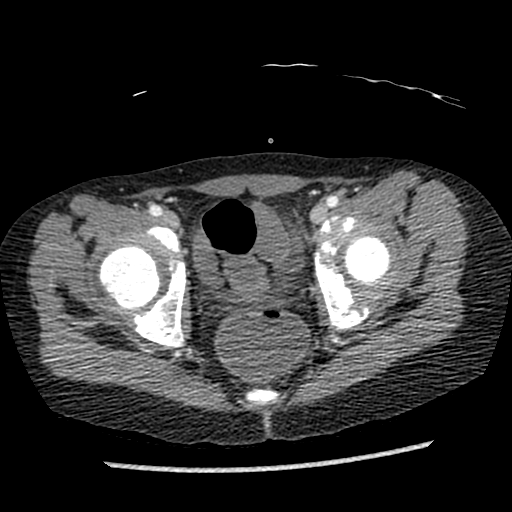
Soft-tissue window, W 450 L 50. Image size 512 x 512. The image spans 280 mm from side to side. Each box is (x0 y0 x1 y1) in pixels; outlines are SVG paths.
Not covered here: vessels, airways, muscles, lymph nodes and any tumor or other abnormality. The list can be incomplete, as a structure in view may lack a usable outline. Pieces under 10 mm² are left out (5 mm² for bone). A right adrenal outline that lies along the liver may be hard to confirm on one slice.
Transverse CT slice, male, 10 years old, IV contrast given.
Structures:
| Organ or tissue | Where |
|---|---|
| Right femoral head | outline M128 246L136 247L149 255L154 262L158 276V288L155 294L145 304L135 308H125L120 305L100 280L101 265L106 257L113 251Z; 8.3 cm² |
| Small intestine | outline M196 232H198L201 235L217 257L221 274V295L213 291L201 279L194 266L192 258V245Z; outline M252 201H260L276 210L289 224L296 228L303 242L305 254L303 270L298 281L284 299L278 298L271 265L266 260L259 258L254 252L259 239V223L251 204Z; 12.6 cm² |
| Large intestine | outline M227 197L244 201L255 215L257 240L253 255L265 266L268 284L263 301L241 303L237 299L226 278L221 256L211 247L200 227L201 214L220 199Z; 13.5 cm² |
| Rectum | outline M254 307L283 308L293 312L307 324L311 333L310 352L302 365L287 377L264 386L249 385L236 379L221 362L215 344L220 324L232 311Z; 18.3 cm² |
| Left femoral head | (346 237 389 281); 4.7 cm² |
| Other bones | outline M178 262H181L185 268V285L180 316L182 340L179 346H168L142 336L135 329L137 325L134 318L136 314L143 316L159 299L166 295Z; outline M153 227H165L171 230L176 236L178 242V250L175 252L171 248L165 247L152 233H150L149 230Z; outline M317 256L321 260V264L330 269L334 274L337 273L342 276L344 285L349 289L353 300L350 310H356L363 318L351 327L340 328L331 322L318 277L316 275L315 258Z; (320 241 334 257); (341 218 351 232) |
| Skin surface | outline M256 152H290L335 158H401L445 170L473 185L510 229L511 239L510 298L497 339L481 373L462 388L395 418L302 441H271L241 448L171 445L144 435L69 419L54 411L26 368L1 298V236L34 204L87 180L144 172L199 158Z |